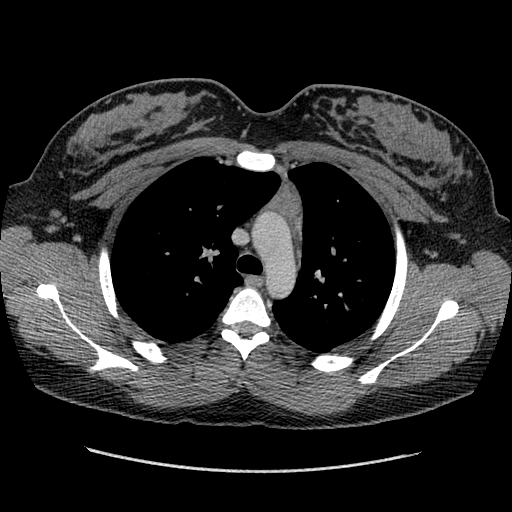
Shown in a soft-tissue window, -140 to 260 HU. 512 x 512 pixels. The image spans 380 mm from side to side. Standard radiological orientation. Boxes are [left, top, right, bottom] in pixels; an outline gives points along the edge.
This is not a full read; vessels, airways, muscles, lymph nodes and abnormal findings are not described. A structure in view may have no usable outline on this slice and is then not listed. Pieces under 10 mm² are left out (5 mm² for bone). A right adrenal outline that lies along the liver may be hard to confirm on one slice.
Axial CT image, 14-year-old girl, IV and oral contrast given.
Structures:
Right breast at outline 182,79 212,82 229,92 251,117 250,130 240,136 189,134 170,139 119,160 85,185 71,191 46,193 33,184 34,171 50,142 72,118 122,90 151,82. The right lung is at outline 195,158 209,158 224,166 253,172 255,211 237,224 229,236 232,244 229,262 240,276 241,284 231,290 223,308 204,331 182,341 167,341 141,327 122,306 112,280 112,252 118,229 131,204 159,178 with a hole 218,203 225,205 217,212 215,206 with a hole 212,242 213,247 221,251 214,258 213,269 205,259 197,259 201,245 208,247 with a hole 196,274 204,283 203,286 193,280. Spinal canal at [238, 322, 256, 336]. The esophagus is at [244, 275, 262, 287]. Thymus: [272, 180, 299, 216]. The left lung is at outline 314,162 337,168 370,196 389,227 393,243 393,280 381,311 358,335 326,351 314,351 296,342 283,330 274,314 274,304 292,293 302,268 304,205 300,191 288,174 295,168 with a hole 332,244 337,250 333,257 329,253 with a hole 318,268 326,278 323,284 313,278 with a hole 339,291 353,312 345,311 337,295. The left breast is at outline 322,85 371,90 409,100 446,119 482,159 489,179 489,205 471,215 448,213 371,155 289,135 284,127 287,107 302,92. The skeleton is at outline 40,284 52,284 55,286 58,291 58,299 63,308 64,313 69,321 79,330 82,335 106,351 126,359 136,366 137,369 132,370 128,367 122,366 111,366 95,370 93,369 92,368 99,359 97,350 86,340 83,339 66,322 58,305 51,298 45,299 37,295 36,290; outline 102,253 107,255 109,262 109,273 111,277 111,284 114,294 115,311 117,314 116,316 114,316 108,309 99,280 99,261; [134, 342, 164, 362]; outline 224,329 232,330 241,339 247,340 250,340 258,332 261,331 267,334 268,340 266,342 258,344 248,353 244,359 239,350 231,342 223,338 221,333; [222, 288, 269, 326]; [238, 151, 274, 170]; [313, 355, 351, 372]; outline 388,360 390,361 381,369 373,382 363,383 360,381 360,378 363,375; outline 398,235 401,238 406,255 407,263 405,283 401,298 393,317 387,327 377,337 373,338 386,307 394,283 398,253; outline 446,300 451,300 457,303 458,310 456,314 450,318 441,320 425,339 413,349 392,359 393,356 410,348 425,335 434,323 441,305. Outer skin contour: outline 166,78 214,80 260,112 280,107 304,88 315,84 375,88 404,96 436,111 468,136 487,165 495,202 510,224 511,239 509,298 491,354 469,393 417,415 371,425 280,429 262,425 145,421 69,403 37,386 18,349 1,294 1,218 10,190 32,171 50,139 80,110 116,90.